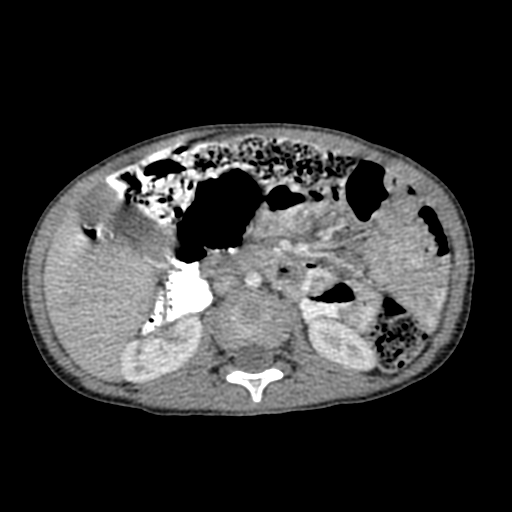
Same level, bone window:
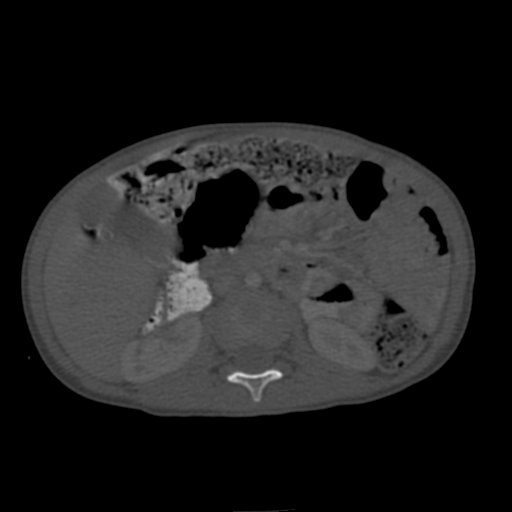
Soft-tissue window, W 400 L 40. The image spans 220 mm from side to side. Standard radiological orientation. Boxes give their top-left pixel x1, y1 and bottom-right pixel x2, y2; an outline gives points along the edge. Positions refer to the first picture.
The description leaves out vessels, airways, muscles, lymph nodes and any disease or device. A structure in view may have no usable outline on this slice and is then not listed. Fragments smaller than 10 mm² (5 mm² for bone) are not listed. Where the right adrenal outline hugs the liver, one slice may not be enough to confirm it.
Axial CT image, 2 y, male, IV and oral contrast given.
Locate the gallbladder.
At x1=78 y1=181 x2=118 y2=226; x1=115 y1=214 x2=165 y2=257.
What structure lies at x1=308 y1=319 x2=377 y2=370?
Left kidney.
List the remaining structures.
Liver: outline [70, 208, 74, 209, 79, 225, 90, 237, 133, 252, 155, 273, 155, 290, 149, 308, 123, 343, 119, 357, 121, 378, 118, 381, 102, 379, 80, 367, 62, 346, 48, 316, 43, 286, 45, 260, 54, 232]
Large bowel: outline [233, 133, 275, 135, 339, 150, 389, 168, 397, 183, 390, 198, 366, 224, 360, 222, 349, 204, 342, 200, 315, 201, 280, 212, 261, 209, 240, 249, 211, 253, 201, 260, 199, 271, 212, 280, 215, 290, 215, 300, 210, 307, 184, 313, 155, 331, 132, 337, 156, 299, 158, 274, 155, 264, 166, 251, 168, 237, 159, 224, 121, 205, 119, 190, 106, 177, 179, 142]; outline [385, 294, 392, 296, 408, 308, 423, 326, 427, 335, 427, 340, 416, 357, 405, 368, 392, 373, 385, 372, 378, 366, 378, 352, 367, 338, 368, 330, 378, 314, 382, 297]; x1=407 y1=183 x2=417 y2=195; outline [426, 203, 432, 205, 439, 214, 449, 238, 452, 252, 445, 257, 440, 258, 434, 255, 436, 249, 436, 242, 417, 215, 419, 209]
Right kidney: outline [186, 316, 197, 316, 201, 321, 201, 338, 195, 354, 178, 369, 154, 379, 144, 382, 127, 380, 123, 376, 120, 366, 125, 345, 160, 332]
Small bowel: outline [403, 178, 407, 178, 404, 191, 408, 198, 428, 197, 416, 205, 414, 215, 431, 240, 431, 257, 436, 261, 449, 259, 433, 334, 406, 303, 386, 290, 381, 292, 363, 335, 333, 316, 319, 316, 306, 321, 294, 298, 251, 267, 218, 277, 205, 272, 202, 267, 202, 263, 212, 256, 245, 250, 262, 212, 278, 216, 307, 206, 341, 202, 357, 225, 368, 228, 393, 199]
Bone: outline [272, 368, 279, 370, 282, 373, 282, 376, 278, 379, 268, 382, 263, 387, 261, 390, 259, 401, 255, 401, 253, 399, 251, 392, 244, 385, 228, 381, 226, 378, 229, 374, 234, 371, 242, 371, 246, 373, 255, 374, 261, 373]
Body surface (skin): outline [252, 122, 307, 124, 352, 134, 411, 158, 449, 189, 467, 222, 474, 255, 469, 314, 453, 351, 434, 371, 388, 395, 358, 403, 265, 415, 156, 414, 99, 401, 66, 385, 49, 368, 37, 349, 22, 296, 26, 249, 45, 208, 79, 174, 129, 146, 197, 126]